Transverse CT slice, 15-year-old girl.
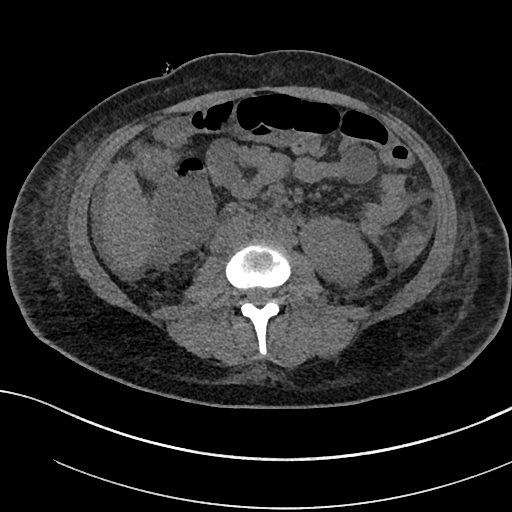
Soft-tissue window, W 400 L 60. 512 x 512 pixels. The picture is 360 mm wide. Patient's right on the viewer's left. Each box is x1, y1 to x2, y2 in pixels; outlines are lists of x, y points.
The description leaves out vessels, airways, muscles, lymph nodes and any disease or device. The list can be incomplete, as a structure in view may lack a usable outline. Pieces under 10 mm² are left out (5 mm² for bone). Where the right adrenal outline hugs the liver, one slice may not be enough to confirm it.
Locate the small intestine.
Outline [219, 138, 228, 138, 238, 145, 265, 145, 291, 161, 302, 157, 294, 154, 291, 148, 295, 140, 301, 139, 307, 151, 306, 156, 328, 163, 344, 159, 356, 145, 366, 144, 377, 156, 377, 172, 364, 183, 334, 177, 307, 184, 295, 177, 286, 177, 265, 185, 252, 199, 239, 200, 227, 189, 213, 185, 206, 166, 207, 148]; outline [269, 92, 289, 94, 334, 105, 339, 110, 337, 130, 332, 133, 301, 131, 295, 128, 275, 127, 263, 121, 247, 130, 239, 127, 234, 121, 238, 100]; outline [384, 173, 401, 173, 407, 176, 404, 186, 408, 196, 408, 206, 397, 221, 389, 223, 383, 228, 379, 239, 374, 243, 368, 240, 362, 233, 360, 216, 364, 204, 377, 205, 380, 202, 380, 181]; 56.9 cm².
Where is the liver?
Outline [119, 159, 126, 160, 137, 175, 147, 199, 150, 216, 147, 267, 142, 271, 128, 274, 113, 269, 104, 248, 103, 224, 108, 179, 112, 166]; 21.9 cm².
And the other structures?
- Large intestine: outline [227, 100, 235, 103, 232, 121, 240, 130, 248, 132, 262, 123, 277, 129, 321, 135, 328, 140, 327, 149, 322, 157, 316, 158, 310, 154, 301, 137, 289, 145, 280, 146, 234, 139, 218, 132, 197, 133, 190, 146, 203, 160, 207, 179, 215, 194, 217, 225, 206, 240, 177, 264, 169, 268, 152, 268, 152, 211, 129, 146, 166, 118]; outline [346, 108, 359, 110, 383, 121, 413, 152, 415, 157, 414, 163, 408, 168, 391, 168, 382, 161, 379, 152, 364, 141, 356, 143, 344, 156, 341, 155, 338, 151, 338, 146, 342, 140, 339, 122, 342, 112]; x1=395 y1=225 x2=425 y2=264; 73.5 cm²
- Left kidney: outline [318, 215, 339, 216, 347, 220, 368, 245, 373, 255, 373, 271, 361, 287, 350, 290, 331, 285, 317, 273, 307, 258, 299, 234, 303, 226]; 20.1 cm²
- Bones: x1=226 y1=246 x2=290 y2=288; outline [270, 302, 277, 304, 278, 311, 276, 314, 270, 316, 267, 320, 265, 328, 265, 353, 263, 354, 259, 348, 258, 335, 254, 324, 248, 316, 245, 316, 242, 313, 241, 307, 245, 303, 250, 303, 260, 310]
- Skin surface: outline [274, 50, 311, 50, 364, 66, 410, 94, 455, 139, 479, 175, 510, 235, 510, 309, 495, 336, 466, 367, 436, 383, 361, 403, 309, 409, 235, 409, 177, 401, 103, 377, 39, 339, 28, 326, 10, 286, 6, 239, 20, 189, 40, 157, 79, 118, 123, 88, 149, 78, 158, 79, 208, 54, 257, 54]